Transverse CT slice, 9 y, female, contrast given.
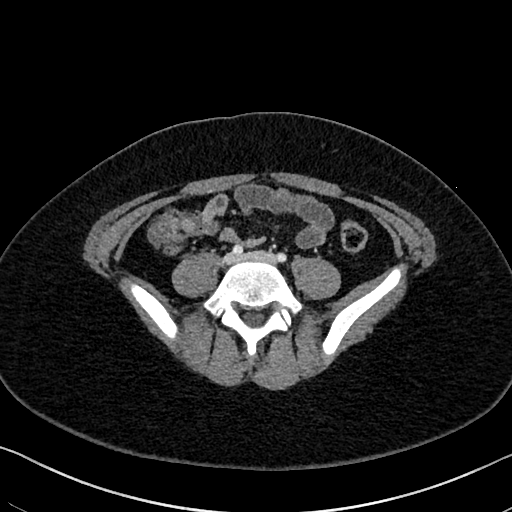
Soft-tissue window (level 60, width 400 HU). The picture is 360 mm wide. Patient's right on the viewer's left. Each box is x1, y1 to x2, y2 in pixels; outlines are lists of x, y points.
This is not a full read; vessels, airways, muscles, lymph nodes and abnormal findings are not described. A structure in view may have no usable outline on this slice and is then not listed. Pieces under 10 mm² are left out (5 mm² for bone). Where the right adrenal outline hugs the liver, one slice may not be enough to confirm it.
On this slice:
The small bowel is at x1=201 y1=194 x2=228 y2=223; outline [226, 227, 234, 229, 236, 236, 242, 240, 252, 240, 263, 236, 266, 236, 266, 239, 259, 245, 254, 247, 247, 247, 240, 243, 224, 239, 224, 229]; outline [240, 184, 266, 187, 280, 186, 298, 194, 309, 194, 317, 201, 326, 204, 333, 214, 334, 223, 328, 231, 325, 241, 309, 249, 299, 247, 295, 243, 294, 237, 306, 229, 308, 225, 302, 217, 294, 213, 286, 211, 273, 213, 266, 208, 257, 208, 245, 216, 233, 194, 233, 189]. Large bowel at outline [168, 207, 184, 211, 196, 211, 203, 225, 216, 221, 220, 224, 219, 230, 214, 235, 189, 236, 185, 240, 185, 247, 175, 255, 164, 253, 150, 242, 147, 232, 150, 223]; x1=219 y1=232 x2=222 y2=240; x1=340 y1=221 x2=367 y2=255. Bone at outline [133, 286, 139, 286, 153, 296, 162, 305, 176, 327, 176, 331, 173, 337, 170, 337, 160, 328, 136, 299, 132, 292]; outline [243, 262, 260, 262, 275, 268, 301, 306, 294, 312, 277, 300, 253, 306, 232, 300, 230, 302, 232, 309, 251, 329, 263, 327, 276, 312, 283, 319, 281, 311, 283, 309, 289, 314, 290, 322, 286, 324, 287, 328, 272, 329, 256, 342, 255, 352, 252, 354, 248, 352, 247, 342, 238, 331, 222, 322, 225, 310, 223, 309, 218, 315, 204, 305, 214, 294, 226, 273, 236, 264]; outline [395, 269, 397, 269, 400, 274, 397, 283, 354, 320, 332, 353, 326, 353, 323, 348, 323, 343, 336, 316, 350, 304, 375, 289]. Body surface (skin): outline [250, 112, 306, 114, 371, 134, 434, 173, 483, 223, 511, 267, 511, 386, 485, 414, 439, 439, 369, 461, 291, 471, 222, 469, 144, 459, 97, 445, 36, 416, 1, 385, 0, 255, 24, 224, 88, 170, 153, 132, 182, 122].